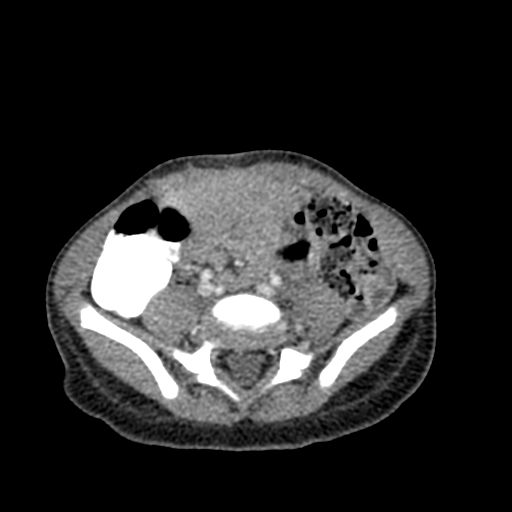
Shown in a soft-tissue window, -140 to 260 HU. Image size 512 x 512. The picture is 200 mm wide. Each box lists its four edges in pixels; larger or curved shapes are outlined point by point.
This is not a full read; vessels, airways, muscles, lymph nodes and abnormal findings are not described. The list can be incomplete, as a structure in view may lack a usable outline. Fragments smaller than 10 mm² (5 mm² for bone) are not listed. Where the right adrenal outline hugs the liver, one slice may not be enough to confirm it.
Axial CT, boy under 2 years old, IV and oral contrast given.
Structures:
Large intestine: outline (148, 196) (181, 208) (190, 217) (192, 230) (189, 239) (181, 243) (179, 258) (171, 264) (172, 273) (167, 283) (148, 299) (138, 315) (124, 317) (118, 310) (105, 309) (95, 302) (91, 283) (114, 220) (127, 206); outline (309, 192) (338, 196) (362, 211) (370, 221) (395, 275) (396, 285) (391, 295) (362, 320) (353, 319) (342, 302) (316, 283) (318, 243) (303, 204)
Small intestine: outline (223, 175) (259, 176) (305, 188) (300, 204) (316, 245) (312, 270) (308, 275) (292, 279) (274, 269) (259, 283) (227, 289) (208, 264) (183, 258) (184, 245) (193, 238) (194, 219) (184, 206) (160, 197) (159, 189) (177, 182)
Bones: outline (87, 305) (92, 307) (107, 320) (140, 339) (155, 353) (178, 387) (177, 395) (175, 397) (167, 398) (162, 394) (153, 374) (134, 351) (97, 331) (82, 327) (80, 310); outline (206, 341) (214, 345) (210, 350) (210, 364) (213, 369) (214, 375) (221, 383) (236, 395) (238, 398) (237, 399) (235, 399) (216, 385) (211, 385) (198, 381) (197, 374) (187, 369) (173, 355) (175, 349) (181, 352) (192, 354) (197, 351); left=212, top=294, right=280, bottom=330; outline (285, 348) (290, 348) (306, 355) (310, 354) (311, 358) (309, 360) (309, 363) (306, 367) (301, 370) (301, 374) (298, 377) (270, 385) (271, 381) (280, 368) (280, 356) (282, 350); outline (390, 308) (394, 308) (396, 312) (393, 323) (358, 347) (346, 360) (331, 384) (328, 386) (321, 386) (319, 379) (320, 374) (331, 361) (342, 342)
Skin surface: outline (255, 149) (298, 152) (327, 164) (397, 210) (419, 232) (431, 254) (436, 277) (436, 338) (429, 369) (412, 395) (389, 416) (365, 429) (322, 443) (288, 450) (220, 451) (163, 448) (129, 440) (82, 411) (66, 393) (46, 315) (46, 285) (52, 264) (64, 244) (85, 222) (118, 199) (153, 167) (181, 156)